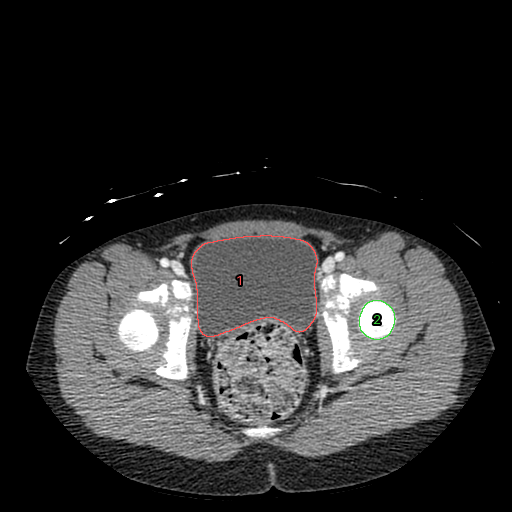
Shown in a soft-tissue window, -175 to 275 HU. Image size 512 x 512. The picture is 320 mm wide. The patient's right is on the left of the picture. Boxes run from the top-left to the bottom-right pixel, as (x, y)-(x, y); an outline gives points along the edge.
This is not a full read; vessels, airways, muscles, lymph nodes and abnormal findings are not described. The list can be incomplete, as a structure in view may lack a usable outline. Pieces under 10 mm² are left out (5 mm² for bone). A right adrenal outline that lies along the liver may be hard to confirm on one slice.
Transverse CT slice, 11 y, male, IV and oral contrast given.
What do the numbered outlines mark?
1: bladder
2: head of the left femur
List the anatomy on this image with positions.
Bladder: outline (260, 235) (300, 239) (314, 250) (317, 263) (314, 273) (316, 314) (313, 321) (299, 332) (278, 319) (265, 317) (218, 335) (202, 334) (198, 327) (197, 290) (191, 268) (194, 252) (207, 242); area 41.7 cm²
Rectum: outline (267, 320) (280, 323) (296, 337) (306, 365) (306, 384) (298, 405) (284, 419) (262, 426) (242, 424) (228, 417) (218, 405) (212, 379) (213, 359) (224, 338) (241, 328); area 31.5 cm²
Head of the right femur: (118, 310)-(158, 351); area 5.3 cm²
Head of the left femur: (359, 300)-(395, 339); area 4.6 cm²
Remaining bones: (138, 284)-(168, 304); outline (185, 317) (188, 317) (190, 319) (189, 330) (185, 345) (185, 362) (187, 372) (181, 379) (173, 379) (162, 376) (158, 374) (156, 370) (166, 362) (164, 354) (167, 349) (166, 344) (170, 332) (170, 322) (179, 321); (172, 280)-(191, 298); (247, 427)-(274, 435); (322, 276)-(335, 290); outline (325, 312) (331, 317) (340, 314) (347, 323) (349, 347) (353, 357) (358, 361) (357, 364) (350, 369) (339, 372) (334, 370) (332, 341) (323, 316); outline (343, 274) (361, 280) (368, 280) (375, 285) (374, 290) (363, 292) (355, 296) (349, 302) (346, 311) (343, 311) (336, 307) (327, 307) (326, 305) (326, 303) (329, 300) (332, 300) (340, 292) (339, 279)
Body surface (skin): outline (244, 204) (301, 206) (395, 226) (439, 248) (467, 279) (491, 337) (487, 363) (448, 423) (423, 448) (389, 473) (350, 487) (304, 493) (268, 491) (255, 495) (194, 495) (161, 489) (125, 475) (88, 448) (58, 417) (32, 379) (28, 353) (38, 316) (50, 287) (67, 266) (122, 234) (196, 212)